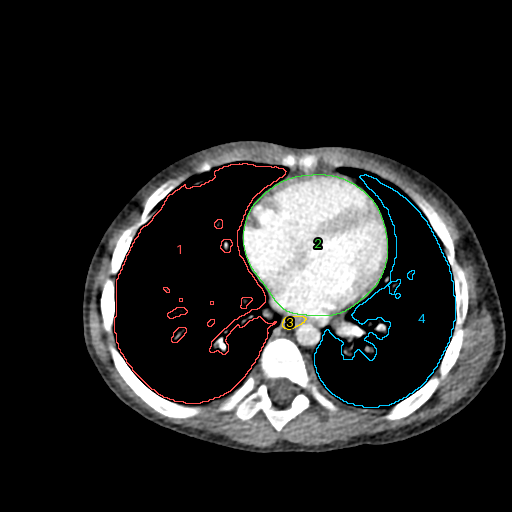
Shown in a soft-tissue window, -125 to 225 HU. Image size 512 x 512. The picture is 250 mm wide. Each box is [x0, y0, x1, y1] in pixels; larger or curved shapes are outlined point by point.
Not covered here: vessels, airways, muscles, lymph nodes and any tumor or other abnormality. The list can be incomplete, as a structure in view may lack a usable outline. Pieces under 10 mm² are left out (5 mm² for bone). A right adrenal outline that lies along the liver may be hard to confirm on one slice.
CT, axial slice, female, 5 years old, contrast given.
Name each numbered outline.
1: right lung
2: heart
3: esophagus
4: left lung
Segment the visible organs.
- Right lung: outline 239,163 276,166 286,171 252,199 237,231 239,254 262,288 265,302 235,319 211,342 209,350 224,354 228,350 226,336 237,324 241,327 258,316 268,323 276,322 267,329 267,338 255,362 230,391 200,403 174,401 151,389 132,370 118,348 114,332 116,279 140,229 152,219 169,194 184,184 187,188 199,186 211,180 215,170 with a hole 224,239 232,243 228,252 220,247 with a hole 177,307 187,311 170,318 167,314 with a hole 179,327 186,331 173,342 173,333
- Heart: outline 312,174 337,176 363,190 377,206 387,238 385,267 376,285 353,306 332,315 297,314 283,309 251,268 243,245 244,225 253,204 279,182
- Spinal canal: [270, 380, 295, 403]
- Esophagus: [282, 316, 306, 329]
- Left lung: outline 364,174 397,191 427,221 449,265 455,296 451,336 433,372 406,397 378,407 354,405 335,396 320,380 314,365 314,353 326,329 343,342 341,353 344,359 351,359 359,349 371,360 376,349 364,338 369,332 380,339 388,333 390,323 380,317 361,324 351,315 359,304 390,281 396,256 396,237 388,210 359,177
- Bones: [101, 280, 114, 330]; outline 127,230 131,230 129,234 131,240 118,269 115,272 113,272 113,253 118,240; outline 112,349 122,358 132,373 156,395 183,408 194,409 196,412 186,417 171,417 153,408 144,401 121,376 117,370; outline 166,183 171,184 173,187 148,211 144,217 142,217 148,199 158,189 161,188 162,185; outline 250,378 253,380 253,385 251,389 231,408 223,409 224,406 231,400 232,397; outline 263,385 266,388 267,396 271,403 269,408 273,411 285,411 290,409 292,407 294,399 299,395 303,395 307,398 308,405 288,420 279,430 272,424 262,408 259,408 249,418 242,419 239,417 237,414 239,406 253,394 256,394 259,388; [262, 339, 307, 386]; [284, 156, 294, 164]; [301, 157, 313, 166]; [315, 391, 333, 408]; outline 434,379 437,380 438,383 429,397 422,404 403,417 396,419 391,419 388,417 398,404; outline 422,206 426,209 431,209 445,226 451,239 453,251 450,247 446,245 442,238 432,227 430,219; outline 458,330 461,330 463,333 458,356 451,367 443,375 441,371 442,362 446,350; [455, 268, 467, 323]
- Skin surface: outline 238,140 268,140 295,145 346,144 378,150 421,170 454,199 469,220 485,254 507,332 499,365 464,408 427,431 390,443 329,451 252,452 203,441 158,425 133,410 111,390 90,357 83,325 86,277 100,240 128,200 159,171 203,148